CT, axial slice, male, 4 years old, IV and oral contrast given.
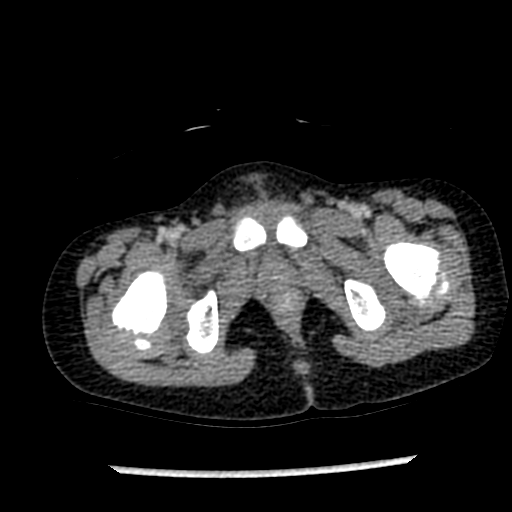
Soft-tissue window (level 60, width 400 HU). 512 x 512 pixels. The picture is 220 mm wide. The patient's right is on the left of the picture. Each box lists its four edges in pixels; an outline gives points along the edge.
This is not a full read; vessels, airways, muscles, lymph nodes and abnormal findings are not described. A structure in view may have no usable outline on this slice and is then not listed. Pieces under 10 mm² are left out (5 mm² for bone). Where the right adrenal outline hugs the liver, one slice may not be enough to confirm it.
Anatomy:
Rectum: outline (290, 288) (299, 289) (305, 298) (305, 303) (297, 316) (291, 319) (281, 320) (268, 312) (265, 306) (265, 301) (268, 296) (281, 293); about 1.8 cm² on this slice
Prostate: outline (280, 259) (291, 264) (299, 272) (299, 281) (296, 285) (292, 287) (286, 287) (276, 290) (268, 290) (262, 288) (260, 286) (260, 268) (262, 264) (264, 262); about 1.9 cm² on this slice
Right proximal femur: outline (149, 269) (157, 270) (162, 274) (168, 301) (167, 310) (161, 324) (150, 335) (142, 336) (116, 327) (112, 322) (111, 315) (116, 304) (134, 279) (141, 272); left=135, top=339, right=151, bottom=349; about 5.3 cm² on this slice
Left proximal femur: outline (393, 240) (408, 240) (438, 250) (439, 265) (437, 277) (427, 300) (421, 307) (416, 307) (410, 302) (412, 296) (397, 286) (384, 264) (384, 251); left=434, top=270, right=450, bottom=296; about 5.3 cm² on this slice
Other bones: outline (210, 291) (214, 292) (217, 301) (218, 339) (210, 351) (200, 353) (192, 348) (186, 337) (189, 331) (187, 313) (193, 304) (203, 299); outline (247, 217) (253, 219) (263, 227) (265, 232) (265, 240) (263, 243) (260, 243) (250, 249) (241, 251) (235, 247) (234, 237) (236, 227) (241, 220); outline (287, 216) (289, 216) (296, 225) (305, 233) (307, 238) (304, 245) (294, 247) (278, 241) (276, 236) (277, 226); outline (347, 280) (354, 280) (370, 286) (379, 303) (383, 307) (385, 317) (381, 324) (375, 329) (365, 330) (360, 327) (353, 318) (344, 289) (344, 283)
Outer skin contour: outline (256, 161) (286, 164) (339, 182) (432, 178) (452, 184) (471, 196) (494, 228) (510, 278) (510, 302) (486, 360) (462, 377) (393, 401) (262, 421) (220, 421) (163, 413) (95, 397) (71, 384) (54, 364) (42, 328) (46, 285) (64, 249) (80, 234) (95, 226) (171, 206) (217, 173) (231, 166)